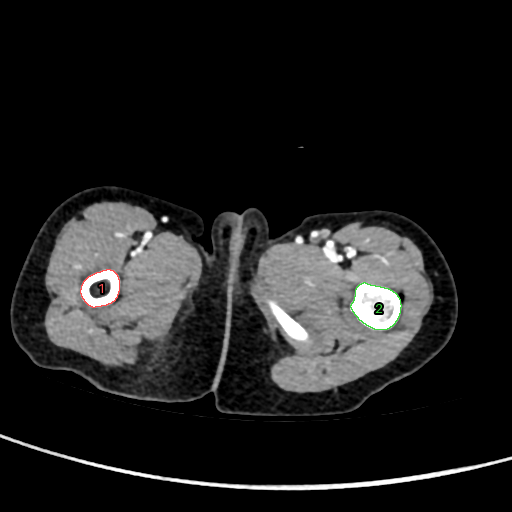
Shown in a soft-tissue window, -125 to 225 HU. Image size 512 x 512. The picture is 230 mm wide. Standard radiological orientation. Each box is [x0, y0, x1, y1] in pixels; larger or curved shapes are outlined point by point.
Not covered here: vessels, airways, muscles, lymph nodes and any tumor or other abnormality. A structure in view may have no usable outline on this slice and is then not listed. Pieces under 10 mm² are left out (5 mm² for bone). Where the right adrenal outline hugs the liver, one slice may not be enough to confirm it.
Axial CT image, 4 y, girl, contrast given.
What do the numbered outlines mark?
1: right proximal femur
2: left proximal femur
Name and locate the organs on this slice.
[{"structure": "right proximal femur", "location": ["[80, 269, 119, 307]"], "area": "2.4 cm²"},
{"structure": "left proximal femur", "location": ["[350, 282, 401, 329]"], "area": "3.7 cm²"},
{"structure": "other bones", "location": ["outline 271,302 280,308 305,331 307,334 305,339 296,339 287,333 274,314 270,305"]},
{"structure": "skin surface", "location": ["outline 102,186 143,192 206,218 250,210 279,229 324,213 379,210 404,216 431,237 451,271 457,293 457,317 453,331 440,351 414,373 351,411 315,417 236,415 206,401 161,403 129,399 99,390 67,373 42,367 23,352 14,337 10,319 14,287 27,253 50,214 71,196"]}]